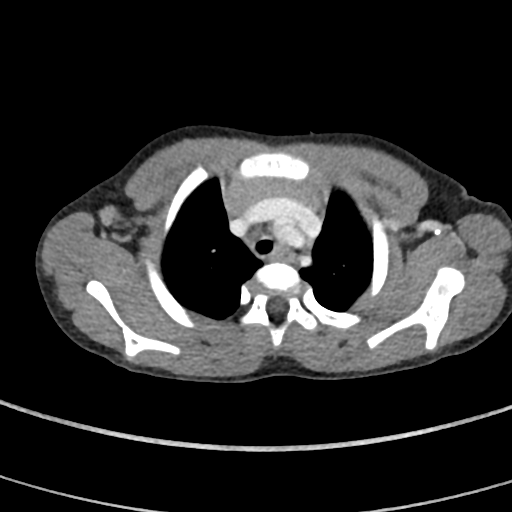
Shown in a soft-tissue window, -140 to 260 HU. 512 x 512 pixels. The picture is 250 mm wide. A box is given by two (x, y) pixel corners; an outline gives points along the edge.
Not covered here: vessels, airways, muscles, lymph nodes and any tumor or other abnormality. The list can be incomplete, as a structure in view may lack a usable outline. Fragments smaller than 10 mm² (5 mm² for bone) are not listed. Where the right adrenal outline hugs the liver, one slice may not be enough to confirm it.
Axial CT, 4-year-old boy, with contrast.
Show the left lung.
Outline (333, 197) (347, 203) (359, 221) (371, 251) (371, 271) (365, 286) (339, 311) (323, 305) (314, 294) (314, 286) (302, 276) (303, 271) (316, 264) (314, 247) (322, 233) (328, 206).
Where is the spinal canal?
At (266, 296)-(288, 319).
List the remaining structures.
Right lung: outline (212, 181) (219, 188) (228, 232) (259, 263) (239, 285) (236, 307) (222, 317) (207, 315) (179, 301) (170, 288) (164, 268) (168, 238) (182, 207) (196, 191)
Thymus: outline (264, 177) (306, 180) (317, 186) (321, 190) (324, 200) (322, 219) (301, 202) (281, 195) (262, 198) (250, 204) (239, 214) (231, 215) (226, 208) (224, 200) (224, 194) (229, 184) (234, 180)
Esophagus: (278, 248)-(296, 263)
Skeleton: outline (92, 280) (98, 281) (107, 290) (119, 318) (134, 333) (145, 338) (157, 340) (175, 346) (178, 348) (179, 352) (174, 354) (171, 352) (156, 349) (143, 349) (134, 355) (129, 356) (125, 351) (126, 346) (122, 327) (110, 315) (104, 306) (86, 289) (88, 283); outline (149, 266) (156, 273) (167, 291) (182, 308) (191, 322) (191, 326) (186, 326) (179, 323) (169, 315) (162, 307) (151, 285); outline (199, 167) (205, 171) (207, 174) (206, 177) (184, 197) (169, 226) (166, 228) (166, 219) (174, 196) (183, 182); outline (260, 154) (288, 155) (305, 163) (308, 167) (308, 171) (306, 175) (301, 179) (259, 174) (244, 176) (241, 173) (242, 163) (246, 159); (241, 286)-(250, 303); outline (259, 294) (267, 297) (265, 302) (265, 312) (267, 314) (268, 324) (264, 325) (260, 323) (245, 323) (243, 321) (243, 318) (251, 309) (255, 297); outline (273, 263) (282, 264) (293, 269) (297, 274) (298, 282) (294, 286) (289, 287) (285, 290) (270, 288) (265, 285) (263, 282) (259, 280) (257, 273) (265, 266); (271, 327)-(285, 345); outline (291, 298) (296, 298) (300, 306) (314, 318) (316, 324) (313, 328) (308, 329) (295, 319) (289, 322) (288, 321) (287, 314) (290, 309) (289, 301); outline (306, 293) (312, 294) (317, 303) (327, 310) (338, 313) (347, 313) (356, 316) (358, 318) (358, 321) (346, 328) (340, 328) (334, 325) (323, 323) (304, 303) (303, 297); outline (443, 267) (457, 270) (463, 276) (464, 284) (461, 290) (453, 295) (449, 301) (447, 318) (437, 336) (435, 345) (430, 349) (426, 347) (426, 328) (420, 323) (415, 323) (395, 331) (371, 348) (367, 341) (372, 336) (410, 316) (421, 306) (438, 270); outline (374, 221) (379, 222) (382, 227) (381, 229) (385, 235) (387, 242) (388, 253) (387, 271) (385, 279) (378, 292) (373, 295) (372, 286) (374, 271)
Outer skin contour: outline (197, 124) (275, 134) (321, 131) (371, 134) (406, 149) (476, 196) (509, 211) (510, 320) (484, 341) (458, 355) (406, 371) (339, 381) (297, 377) (273, 377) (248, 383) (178, 381) (128, 371) (84, 349) (56, 323) (40, 290) (36, 251) (42, 233) (63, 207) (114, 173) (148, 142) (174, 128)